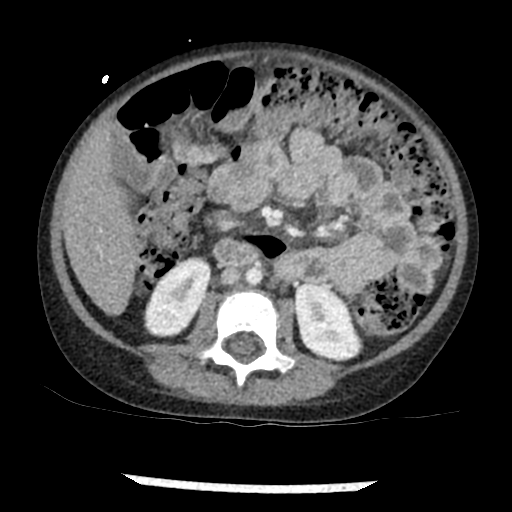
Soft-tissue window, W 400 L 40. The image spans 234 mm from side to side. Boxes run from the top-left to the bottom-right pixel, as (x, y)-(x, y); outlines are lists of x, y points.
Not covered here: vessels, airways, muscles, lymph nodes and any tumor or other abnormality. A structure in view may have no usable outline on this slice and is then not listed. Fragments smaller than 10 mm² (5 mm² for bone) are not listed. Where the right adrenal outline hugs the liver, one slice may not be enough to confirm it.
Pediatric CT, axial slice, girl aged 3, with intravenous contrast.
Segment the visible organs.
[{"structure": "liver", "location": ["outline (103, 122) (107, 123) (121, 208) (137, 246) (131, 293) (125, 308) (117, 315) (104, 312) (80, 283) (68, 255) (62, 221) (66, 191) (74, 168) (88, 140)"]},
{"structure": "small intestine", "location": ["outline (212, 59) (247, 63) (263, 76) (246, 123) (248, 137) (281, 144) (295, 127) (302, 126) (317, 132) (326, 143) (337, 145) (345, 158) (358, 152) (376, 164) (405, 202) (413, 227) (438, 246) (442, 263) (429, 292) (403, 283) (394, 267) (368, 282) (351, 298) (342, 295) (328, 281) (283, 283) (276, 273) (276, 264) (290, 249) (330, 247) (349, 239) (358, 227) (357, 213) (343, 207) (334, 218) (327, 220) (314, 209) (293, 208) (269, 200) (248, 211) (232, 214) (206, 196) (210, 175) (221, 163) (218, 159) (204, 164) (176, 162) (170, 181) (149, 190) (131, 209) (124, 210) (109, 129) (112, 112) (133, 92) (157, 78)"]},
{"structure": "large intestine", "location": ["outline (179, 163) (200, 165) (209, 170) (202, 206) (190, 226) (189, 255) (159, 278) (144, 301) (133, 291) (139, 239) (130, 216) (153, 190) (171, 183)", "outline (252, 230) (272, 232) (287, 241) (289, 246) (286, 251) (277, 259) (273, 261) (267, 261) (257, 248) (239, 238) (241, 234)", "outline (286, 62) (322, 66) (356, 78) (417, 124) (437, 156) (453, 193) (458, 239) (452, 259) (443, 256) (435, 238) (414, 225) (411, 206) (386, 168) (367, 151) (338, 143) (299, 121) (291, 123) (281, 141) (258, 139) (249, 134) (252, 111) (267, 75) (276, 64)", "outline (393, 270) (406, 287) (427, 294) (427, 300) (415, 321) (404, 331) (385, 336) (368, 335) (357, 323) (351, 309) (352, 303) (371, 282)"]},
{"structure": "right kidney", "location": ["outline (191, 256) (200, 256) (210, 265) (209, 280) (199, 306) (189, 323) (178, 334) (171, 337) (153, 335) (146, 328) (145, 311) (156, 285) (169, 270)"]},
{"structure": "duodenum", "location": ["(213, 238)-(259, 266)"]},
{"structure": "left kidney", "location": ["outline (308, 283) (317, 284) (332, 291) (345, 303) (351, 322) (362, 342) (361, 350) (352, 359) (337, 361) (324, 358) (309, 349) (302, 341) (296, 313) (295, 293) (298, 286)"]},
{"structure": "bones", "location": ["outline (243, 292) (260, 294) (270, 301) (276, 314) (275, 346) (283, 356) (293, 360) (293, 364) (284, 371) (278, 367) (269, 370) (254, 369) (246, 374) (240, 385) (236, 371) (231, 366) (218, 364) (211, 356) (203, 356) (204, 352) (212, 348) (218, 339) (217, 320) (221, 306) (228, 297) with a hole (244, 329) (253, 330) (266, 346) (265, 353) (247, 365) (238, 363) (220, 347) (220, 342) (224, 337)"]},
{"structure": "skin surface", "location": ["outline (253, 39) (288, 41) (331, 50) (390, 80) (407, 93) (443, 132) (465, 170) (473, 193) (478, 225) (477, 265) (469, 298) (455, 328) (429, 366) (407, 390) (369, 413) (340, 423) (288, 426) (245, 420) (224, 421) (177, 417) (127, 405) (96, 388) (70, 364) (52, 334) (42, 302) (37, 261) (42, 201) (53, 169) (81, 123) (117, 90) (174, 57) (214, 44)"]}]